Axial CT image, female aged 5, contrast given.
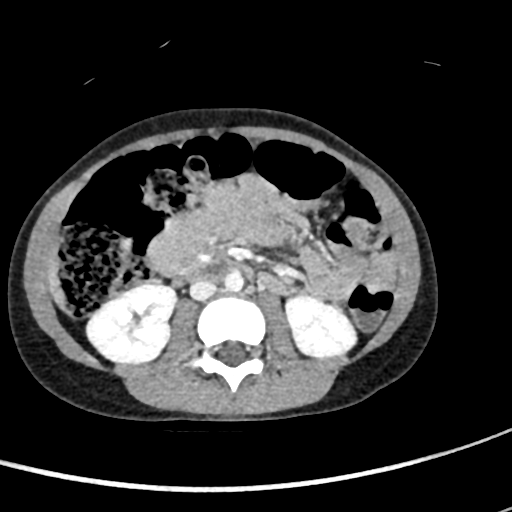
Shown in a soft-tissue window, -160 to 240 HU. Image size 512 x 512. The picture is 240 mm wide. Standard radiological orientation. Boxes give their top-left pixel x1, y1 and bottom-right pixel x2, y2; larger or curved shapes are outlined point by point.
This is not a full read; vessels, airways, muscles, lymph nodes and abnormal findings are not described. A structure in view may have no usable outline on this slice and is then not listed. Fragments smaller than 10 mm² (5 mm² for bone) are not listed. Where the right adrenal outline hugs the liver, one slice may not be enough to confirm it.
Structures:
[{"structure": "liver", "location": ["outline [53, 257, 55, 258, 55, 272, 57, 279, 65, 298, 65, 310, 59, 307, 51, 291, 49, 279, 49, 266, 50, 261]"], "area": "1.0 cm²"},
{"structure": "duodenum", "location": ["outline [216, 256, 226, 257, 238, 263, 249, 266, 253, 270, 253, 276, 248, 279, 237, 269, 234, 269, 230, 271, 220, 283, 209, 280, 197, 280, 190, 282, 187, 279, 187, 274, 191, 268, 198, 264, 208, 261]"], "area": "2.4 cm²"},
{"structure": "small intestine", "location": ["outline [249, 174, 270, 186, 281, 201, 306, 209, 309, 227, 303, 227, 286, 213, 278, 211, 271, 218, 272, 223, 293, 230, 282, 245, 263, 246, 244, 238, 220, 238, 214, 233, 206, 238, 208, 245, 228, 248, 227, 254, 196, 253, 199, 261, 184, 267, 177, 275, 162, 275, 150, 258, 149, 250, 164, 231, 168, 220, 200, 201, 213, 187]", "outline [261, 271, 267, 272, 287, 286, 304, 288, 307, 292, 291, 294, 286, 296, 271, 293, 263, 286, 259, 279, 258, 274]", "outline [306, 244, 314, 247, 332, 266, 339, 265, 354, 252, 387, 252, 395, 244, 396, 287, 372, 288, 367, 283, 360, 282, 351, 289, 343, 309, 340, 309, 312, 294, 310, 282, 299, 258, 299, 251]"], "area": "27.0 cm²"},
{"structure": "large intestine", "location": ["outline [212, 132, 283, 139, 330, 153, 369, 190, 387, 221, 393, 245, 387, 251, 352, 251, 345, 259, 339, 260, 324, 237, 326, 227, 343, 210, 342, 199, 337, 193, 328, 193, 322, 204, 316, 207, 296, 205, 283, 200, 276, 189, 259, 175, 245, 173, 212, 185, 200, 198, 167, 218, 161, 232, 147, 248, 147, 257, 155, 270, 150, 280, 112, 297, 86, 318, 70, 317, 58, 275, 57, 236, 62, 218, 78, 191, 100, 166, 122, 153]", "outline [360, 284, 366, 285, 372, 291, 390, 289, 394, 293, 393, 303, 387, 316, 382, 324, 371, 333, 363, 333, 358, 330, 346, 313, 346, 306, 350, 295]"], "area": "62.4 cm²"},
{"structure": "right kidney", "location": ["outline [141, 285, 167, 286, 175, 291, 176, 302, 167, 321, 169, 339, 159, 355, 145, 363, 112, 361, 90, 342, 86, 326, 103, 305]"], "area": "11.7 cm²"},
{"structure": "left kidney", "location": ["outline [299, 295, 314, 298, 340, 311, 356, 332, 357, 341, 354, 347, 346, 353, 327, 357, 312, 357, 302, 353, 296, 346, 285, 311, 286, 299]"], "area": "7.3 cm²"},
{"structure": "bones", "location": ["outline [205, 352, 207, 352, 209, 356, 215, 360, 233, 368, 237, 367, 246, 361, 256, 358, 262, 363, 262, 369, 257, 374, 246, 374, 239, 382, 235, 391, 232, 391, 226, 379, 221, 374, 217, 372, 206, 372, 201, 366, 193, 365, 193, 362, 195, 360, 200, 359]", "outline [229, 297, 251, 302, 259, 309, 264, 321, 264, 333, 256, 345, 248, 344, 238, 339, 225, 339, 206, 347, 200, 337, 198, 322, 203, 310, 209, 303, 220, 298]"]},
{"structure": "skin surface", "location": ["outline [195, 108, 261, 108, 309, 120, 369, 158, 408, 196, 423, 222, 431, 245, 437, 278, 437, 313, 424, 349, 399, 378, 354, 405, 316, 415, 251, 422, 156, 422, 113, 418, 76, 407, 47, 390, 29, 371, 12, 335, 6, 284, 14, 244, 30, 210, 67, 169, 109, 136, 151, 116]"]}]